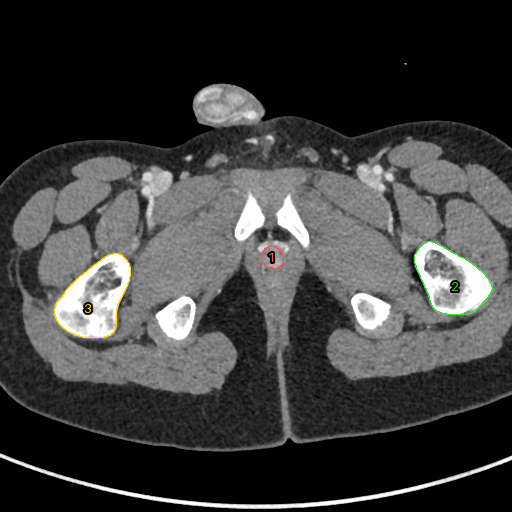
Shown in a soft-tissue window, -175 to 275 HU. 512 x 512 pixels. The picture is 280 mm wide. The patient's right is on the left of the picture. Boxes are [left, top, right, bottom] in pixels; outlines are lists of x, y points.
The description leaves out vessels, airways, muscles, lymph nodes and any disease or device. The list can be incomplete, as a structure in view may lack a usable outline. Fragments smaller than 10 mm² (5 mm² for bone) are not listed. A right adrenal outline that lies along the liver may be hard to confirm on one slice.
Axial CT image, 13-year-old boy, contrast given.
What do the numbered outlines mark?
1: prostate gland
2: upper left femur
3: upper right femur
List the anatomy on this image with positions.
- Prostate gland: [260, 246, 283, 268]
- Upper right femur: outline 113,253 121,254 130,267 129,281 117,305 114,331 104,337 82,337 67,331 56,320 54,314 56,302 80,275
- Upper left femur: outline 427,241 435,242 465,258 489,279 492,290 475,311 466,314 446,314 432,307 414,263 414,254
- Remaining bones: [156, 296, 195, 339]; outline 250,194 255,199 264,219 263,223 246,238 239,240 235,236 235,228 246,205 248,196; outline 288,195 303,226 308,233 309,241 306,246 304,246 288,229 278,223 277,212 284,204 284,200; [351, 293, 389, 329]
- Body surface (skin): outline 214,84 231,84 246,90 271,114 306,118 349,135 420,120 447,120 474,126 510,143 510,397 384,433 330,438 313,443 288,439 274,447 218,452 143,447 90,435 49,421 1,391 1,178 31,156 67,142 125,140 156,147 183,142 198,128 194,111 198,93